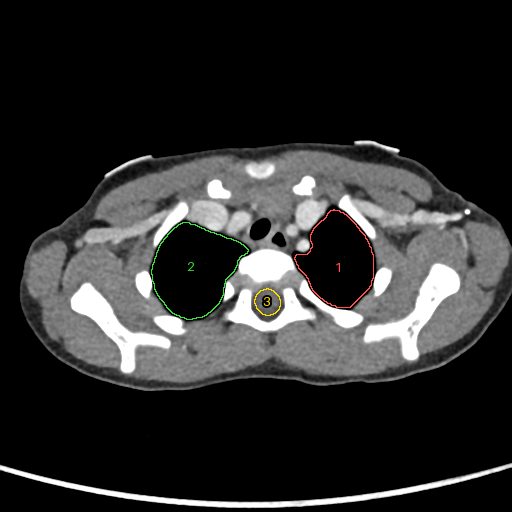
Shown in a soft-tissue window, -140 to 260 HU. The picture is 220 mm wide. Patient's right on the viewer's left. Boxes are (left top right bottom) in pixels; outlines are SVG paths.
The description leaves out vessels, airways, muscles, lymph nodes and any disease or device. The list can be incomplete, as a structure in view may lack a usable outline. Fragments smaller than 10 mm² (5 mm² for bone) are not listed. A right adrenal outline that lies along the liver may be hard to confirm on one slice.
Pediatric CT, axial slice, 2 y, male, with contrast.
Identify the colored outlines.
1: left lung
2: right lung
3: vertebral canal
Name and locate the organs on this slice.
Right lung: outline M182 222L236 240L248 249L225 280L219 303L206 315L192 319L180 317L166 307L154 289L151 274L160 243Z; area 11.7 cm². Vertebral canal: (254 288 280 315). Esophagus at (266 230 287 249). Left lung: outline M333 209L343 212L356 224L365 235L373 254L371 285L350 307H336L320 298L312 290L294 259L296 254H306L310 250L313 228Z; area 9.7 cm². The bone is at outline M85 283H89L101 295L109 304L118 322L128 331L162 336L169 341V346L165 348L157 345L138 344L134 348V368L130 372L123 371L121 369L122 356L118 345L93 319L77 312L71 307L72 296Z; (135 271 151 297); outline M181 202L185 203L187 206V213L172 225L155 245L154 237L156 233L162 226L167 216Z; (154 315 184 334); (207 179 230 198); (224 282 234 299); outline M286 288L293 290L299 304L313 315L312 318L294 320L274 330H259L245 323L235 322L229 319L227 316L235 308L240 292L244 289H248L251 292V310L260 320L264 322H271L284 309L285 304L283 291Z; (239 249 294 282); (247 164 273 177); (293 176 314 195); outline M303 280L306 282L311 292L324 304L331 308L355 312L362 317L361 321L351 327H343L338 324L330 313L321 309L300 292V285Z; outline M345 195L349 198L356 209L373 228L375 233V236L373 238L370 237L361 226L344 209L340 207L339 202Z; outline M437 263L451 268L457 274L459 287L457 291L445 297L437 305L429 319L420 328L416 338L417 357L414 359L404 357L401 340L398 336L365 341L364 336L368 326L397 322L407 317L414 310L420 288L432 266Z; (374 268 391 295). Body surface (skin): outline M354 141L380 143L415 160L451 189L491 214L510 232V305L474 344L451 361L428 371L383 382L316 385L282 379H243L185 390H141L96 379L67 365L44 346L28 324L20 302V280L30 247L41 234L76 210L100 181L121 164L145 156L222 147Z.